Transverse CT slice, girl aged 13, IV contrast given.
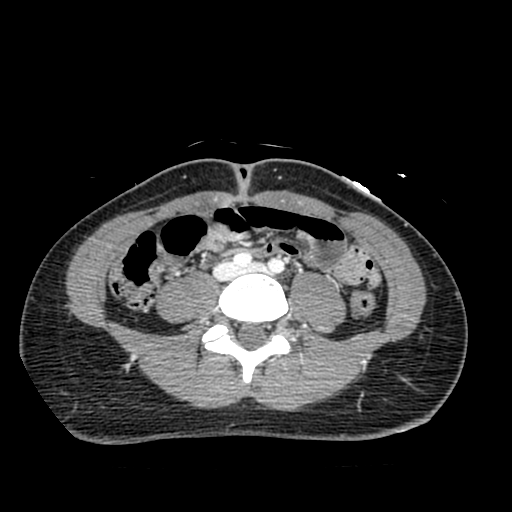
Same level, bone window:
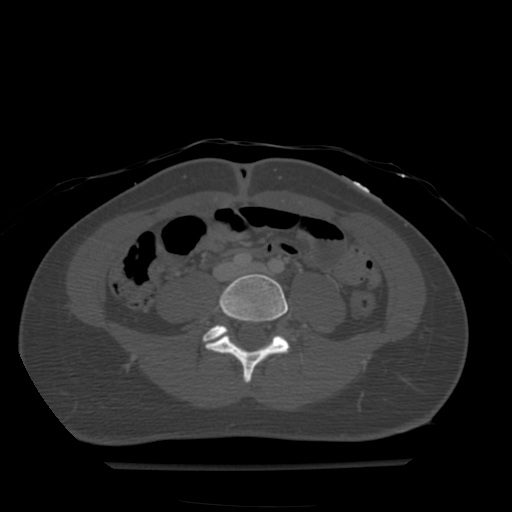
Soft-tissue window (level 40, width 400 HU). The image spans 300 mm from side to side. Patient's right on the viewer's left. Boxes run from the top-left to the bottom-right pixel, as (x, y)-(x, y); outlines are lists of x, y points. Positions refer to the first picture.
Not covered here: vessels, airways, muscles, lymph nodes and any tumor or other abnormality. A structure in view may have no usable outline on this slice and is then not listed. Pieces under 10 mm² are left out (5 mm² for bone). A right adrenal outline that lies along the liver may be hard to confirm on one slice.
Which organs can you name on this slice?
Large intestine and small intestine.
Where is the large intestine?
Outline (146, 229) (153, 230) (157, 235) (156, 248) (164, 267) (160, 276) (162, 283) (152, 310) (141, 312) (127, 307) (112, 295) (108, 288) (108, 273) (124, 247) (137, 234); (350, 289)-(376, 320).
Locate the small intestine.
Outline (234, 205) (296, 211) (337, 223) (347, 237) (375, 262) (381, 272) (381, 284) (373, 289) (364, 279) (357, 285) (348, 285) (329, 271) (310, 269) (296, 257) (281, 252) (258, 257) (242, 250) (223, 256) (210, 249) (200, 249) (181, 267) (165, 264) (158, 248) (158, 230) (165, 221) (189, 212) with a hole (264, 230) (295, 230) (297, 234) (273, 237) (260, 247) (229, 249) (225, 246) (226, 243) (247, 239) (254, 231).
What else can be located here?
- Skeleton: outline (216, 324) (224, 325) (228, 330) (227, 334) (230, 339) (247, 351) (253, 351) (264, 346) (271, 340) (272, 336) (279, 334) (287, 340) (290, 347) (287, 353) (269, 355) (257, 364) (250, 381) (246, 383) (242, 377) (242, 365) (235, 357) (230, 354) (215, 352) (205, 347) (202, 337); outline (256, 273) (264, 274) (274, 279) (281, 286) (288, 304) (288, 309) (284, 314) (272, 320) (254, 322) (230, 317) (219, 306) (216, 309) (220, 295) (228, 285) (233, 281) (248, 278)
- Outer skin contour: outline (197, 158) (220, 158) (240, 164) (265, 158) (312, 162) (348, 178) (360, 190) (376, 196) (431, 243) (447, 265) (463, 299) (467, 316) (467, 352) (456, 385) (426, 423) (366, 441) (240, 435) (165, 438) (133, 445) (89, 443) (66, 428) (40, 394) (19, 351) (20, 317) (32, 278) (52, 245) (81, 218) (153, 174)